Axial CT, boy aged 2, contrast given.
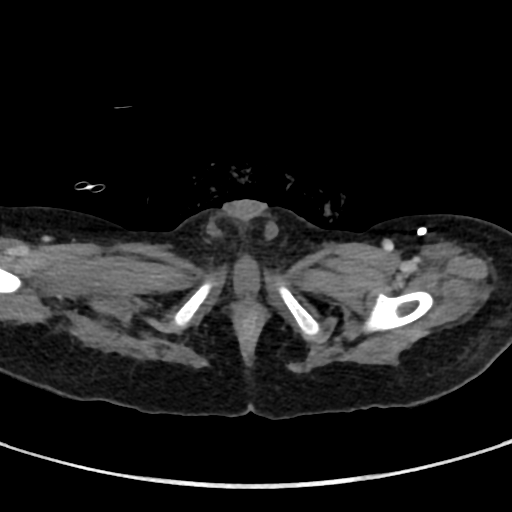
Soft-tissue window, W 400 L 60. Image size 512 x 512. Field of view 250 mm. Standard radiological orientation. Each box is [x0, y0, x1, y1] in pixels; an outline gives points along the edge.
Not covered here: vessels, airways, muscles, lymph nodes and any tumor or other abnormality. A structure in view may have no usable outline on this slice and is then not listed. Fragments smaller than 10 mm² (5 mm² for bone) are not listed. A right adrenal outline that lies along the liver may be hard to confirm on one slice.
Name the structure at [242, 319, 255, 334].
Rectum.
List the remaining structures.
- Gonad (testis): [265, 221, 277, 239]
- Left proximal femur: [364, 292, 432, 332]; 4.3 cm²
- Other bones: [0, 269, 19, 292]; outline 206,284 209,287 202,301 191,316 186,321 179,324 176,321 176,315 178,312 195,293; outline 282,288 286,289 290,293 298,304 317,324 317,330 314,333 307,333 300,326 282,296 280,290
- Skin surface: outline 246,198 286,208 321,230 359,233 386,220 412,214 460,214 510,228 510,350 460,389 423,405 332,412 293,419 154,415 108,403 66,399 1,376 1,207 65,208 127,228 164,232 172,230 199,210 218,208 230,200